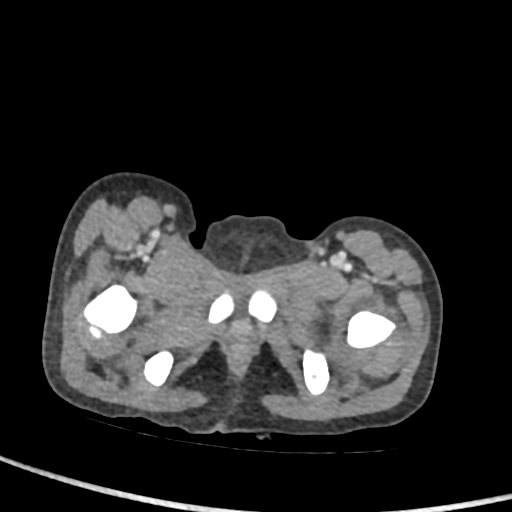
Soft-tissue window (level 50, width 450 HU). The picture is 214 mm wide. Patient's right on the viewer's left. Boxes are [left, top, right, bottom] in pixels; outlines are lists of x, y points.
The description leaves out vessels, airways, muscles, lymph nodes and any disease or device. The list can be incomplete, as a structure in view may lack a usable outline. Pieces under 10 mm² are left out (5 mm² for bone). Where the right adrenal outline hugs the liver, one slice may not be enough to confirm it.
Axial CT image, girl aged 4, contrast given.
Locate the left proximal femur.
At [346, 310, 394, 348].
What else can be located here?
- Rectum: [228, 342, 249, 367]
- Right proximal femur: [84, 285, 136, 339]
- Other bones: [144, 351, 173, 386]; [208, 293, 233, 323]; [249, 290, 276, 322]; [303, 350, 329, 394]
- Outer skin contour: outline 118,172 155,176 182,191 192,205 196,223 188,239 195,249 203,246 206,231 212,223 240,215 275,220 299,241 309,241 333,222 351,216 383,220 405,232 431,263 442,297 437,366 424,401 406,418 391,425 333,436 299,436 287,432 193,434 140,420 98,415 64,400 51,387 42,360 43,324 54,254 64,222 78,197 98,179